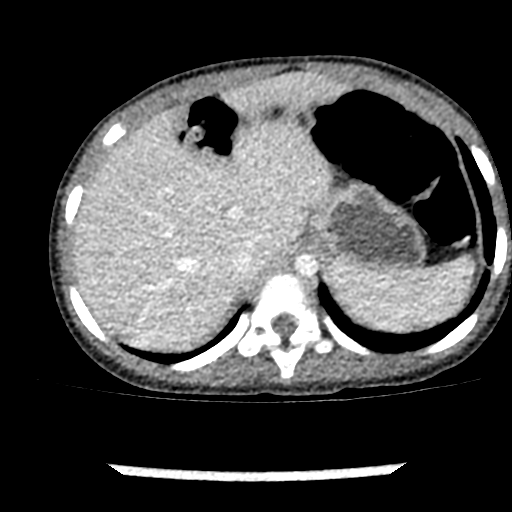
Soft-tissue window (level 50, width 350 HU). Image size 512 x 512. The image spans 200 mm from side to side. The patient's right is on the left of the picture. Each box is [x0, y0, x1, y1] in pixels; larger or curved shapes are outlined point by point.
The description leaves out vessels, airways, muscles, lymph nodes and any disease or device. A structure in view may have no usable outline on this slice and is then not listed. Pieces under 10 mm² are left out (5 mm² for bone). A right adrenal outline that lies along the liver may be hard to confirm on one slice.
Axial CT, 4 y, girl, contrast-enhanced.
On this slice:
[{"structure": "liver", "location": ["outline 289,72 308,72 346,86 331,98 305,101 294,115 295,127 312,144 331,173 329,192 322,206 309,213 299,235 265,263 250,286 231,299 217,326 199,343 179,351 156,351 139,348 117,338 101,323 86,301 75,263 78,215 96,172 132,134 171,108 174,110 170,120 173,141 197,160 226,164 234,155 243,118 222,94 with a hole 270,100 280,100 288,105 289,113 283,121 269,123 257,114 257,107"]},
{"structure": "right lung", "location": ["[145, 354, 190, 362]", "[219, 318, 235, 336]"]},
{"structure": "large bowel", "location": ["outline 207,94 220,97 234,108 240,117 232,155 223,163 207,161 190,153 175,140 172,133 173,119 178,106", "[258, 102, 288, 121]", "outline 356,87 376,90 394,98 434,122 449,137 459,157 476,211 478,241 473,248 457,251 435,244 409,214 377,189 335,169 297,126 296,114 308,102 326,102"]},
{"structure": "vertebral canal", "location": ["[273, 314, 295, 336]"]},
{"structure": "stomach", "location": ["outline 353,183 370,187 412,220 425,243 425,256 419,264 394,272 358,267 333,252 324,238 309,225 310,217 320,212 335,191"]},
{"structure": "left lung", "location": ["outline 484,277 486,278 486,282 480,299 472,311 452,329 430,343 414,349 401,349 398,351 373,349 351,337 338,326 320,297 321,288 323,287 339,313 352,326 362,332 368,332 377,336 380,334 390,336 415,336 456,319 470,305", "outline 461,146 466,148 471,155 481,175 481,179 485,185 489,197 491,215 495,221 495,242 493,244 493,255 490,260 488,260 486,257 486,248 484,245 484,221 482,218 482,210 478,202 476,190 472,184 470,174 464,162 464,156 462,154"]},
{"structure": "spleen", "location": ["outline 466,253 472,257 474,266 469,291 461,306 438,323 412,331 380,329 359,320 340,299 330,274 330,264 334,260 368,272 393,274 444,264"]},
{"structure": "bone", "location": ["[65, 186, 83, 223]", "outline 73,287 79,294 91,316 103,333 105,339 102,340 93,334 80,319 70,297 70,290", "[103, 124, 125, 145]", "outline 278,275 290,275 298,281 304,300 301,302 315,315 319,330 319,338 305,344 289,377 282,376 281,369 271,353 273,349 287,353 301,345 290,340 299,320 287,311 281,311 270,320 272,330 280,339 276,345 263,344 250,356 242,354 236,343 214,360 195,369 183,371 173,367 219,343 234,329 243,314 250,321 268,281", "[316, 341, 331, 352]", "outline 326,318 328,318 348,338 365,349 367,353 353,351 340,344 335,339 324,321", "outline 474,314 476,316 476,320 473,327 460,340 442,350 436,352 428,351 432,346 443,339 460,324", "[472, 146, 492, 184]", "[494, 228, 507, 273]"]},
{"structure": "body surface (skin)", "location": ["outline 283,55 348,55 382,61 428,81 463,110 477,133 497,192 510,208 510,213 507,213 511,239 507,299 510,304 482,343 464,360 439,375 408,385 306,397 230,397 164,393 126,383 103,369 80,347 56,302 50,276 48,242 53,204 62,176 91,130 111,111 152,84 218,62"]}]